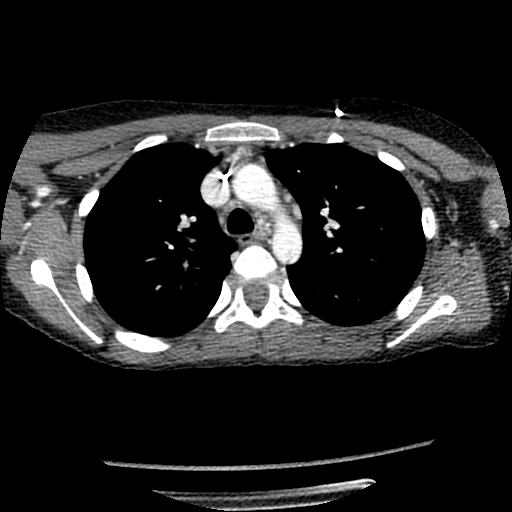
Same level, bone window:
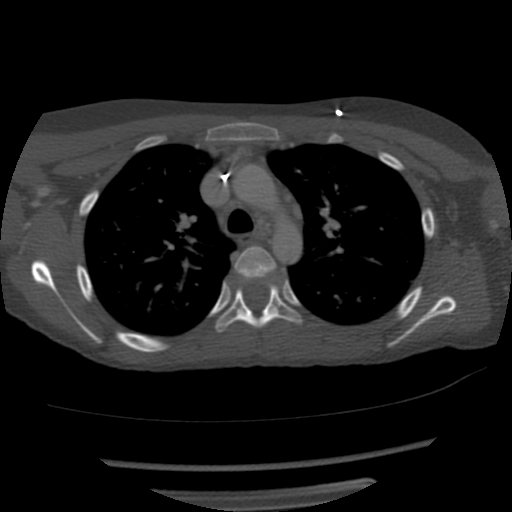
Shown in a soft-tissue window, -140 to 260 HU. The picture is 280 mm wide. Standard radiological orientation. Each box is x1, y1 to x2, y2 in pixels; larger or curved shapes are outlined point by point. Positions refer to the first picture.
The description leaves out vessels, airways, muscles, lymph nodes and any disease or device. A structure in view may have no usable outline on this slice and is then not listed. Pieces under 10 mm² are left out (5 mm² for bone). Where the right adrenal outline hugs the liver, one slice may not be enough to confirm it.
CT, axial slice, 10-year-old male, IV contrast given.
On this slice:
Spinal canal: x1=243 y1=285 x2=269 y2=309
Right lung: outline [164, 144, 186, 144, 206, 152, 214, 160, 199, 183, 199, 194, 215, 215, 218, 229, 235, 244, 229, 254, 229, 269, 211, 309, 196, 325, 177, 335, 143, 333, 117, 321, 96, 295, 84, 250, 86, 220, 108, 183, 134, 155] with a hole [181, 211, 198, 219, 187, 230, 177, 232, 175, 224] with a hole [184, 259, 190, 264, 185, 272, 181, 266]
Left lung: outline [302, 144, 343, 144, 367, 154, 398, 172, 417, 200, 424, 248, 421, 266, 401, 299, 376, 319, 354, 325, 340, 325, 323, 319, 302, 304, 290, 284, 288, 267, 302, 257, 304, 250, 304, 218, 299, 203, 272, 172, 266, 156, 272, 150, 286, 150] with a hole [324, 197, 330, 203, 331, 216, 341, 225, 334, 232, 334, 238, 328, 238, 321, 229, 325, 221, 319, 215, 319, 209, 325, 205] with a hole [338, 245, 343, 248, 343, 252, 330, 255, 329, 253]
Esophagus: x1=237 y1=234 x2=255 y2=246
Bones: outline [39, 259, 43, 259, 47, 264, 51, 272, 51, 276, 55, 284, 55, 287, 66, 305, 73, 314, 101, 340, 100, 343, 91, 338, 80, 327, 58, 296, 49, 287, 44, 284, 38, 284, 32, 279, 30, 267, 34, 260]; x1=76 y1=265 x2=91 y2=300; x1=79 y1=190 x2=98 y2=215; outline [119, 331, 136, 333, 151, 339, 155, 339, 166, 347, 151, 352, 136, 350, 123, 344, 117, 338, 117, 333]; x1=135 y1=135 x2=164 y2=150; x1=206 y1=122 x2=279 y2=141; x1=210 y1=281 x2=231 y2=315; outline [270, 284, 278, 287, 278, 295, 281, 300, 300, 316, 300, 323, 288, 321, 283, 318, 274, 318, 262, 326, 253, 326, 244, 321, 236, 320, 222, 331, 218, 331, 216, 329, 216, 321, 231, 305, 234, 300, 235, 292, 238, 289, 242, 292, 245, 304, 251, 310, 254, 317, 258, 319, 262, 315, 262, 310, 268, 302]; x1=234 y1=246 x2=275 y2=279; x1=281 y1=280 x2=299 y2=305; x1=328 y1=133 x2=342 y2=142; x1=379 y1=152 x2=403 y2=169; outline [443, 295, 451, 296, 456, 302, 456, 307, 451, 313, 440, 314, 430, 318, 397, 343, 388, 346, 390, 342, 395, 340, 409, 329]; outline [418, 286, 421, 288, 421, 297, 413, 309, 405, 317, 399, 318, 397, 313, 398, 306, 402, 300]; x1=422 y1=208 x2=436 y2=237
Skin surface: outline [347, 97, 394, 100, 437, 114, 466, 131, 491, 158, 510, 210, 511, 272, 510, 299, 497, 335, 487, 345, 431, 349, 393, 361, 369, 364, 136, 370, 97, 362, 49, 338, 16, 317, 2, 300, 1, 210, 22, 151, 34, 128, 46, 115, 58, 110, 125, 99, 295, 104]